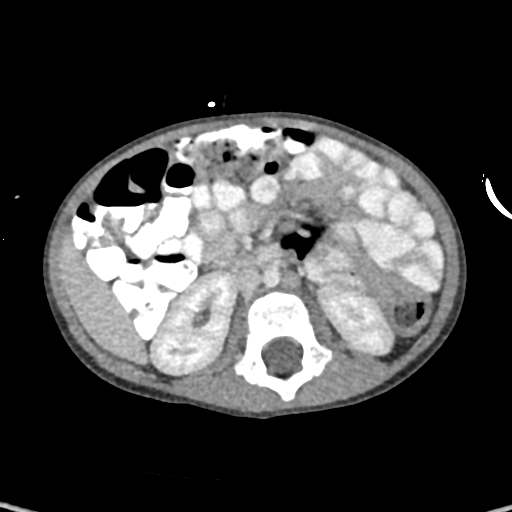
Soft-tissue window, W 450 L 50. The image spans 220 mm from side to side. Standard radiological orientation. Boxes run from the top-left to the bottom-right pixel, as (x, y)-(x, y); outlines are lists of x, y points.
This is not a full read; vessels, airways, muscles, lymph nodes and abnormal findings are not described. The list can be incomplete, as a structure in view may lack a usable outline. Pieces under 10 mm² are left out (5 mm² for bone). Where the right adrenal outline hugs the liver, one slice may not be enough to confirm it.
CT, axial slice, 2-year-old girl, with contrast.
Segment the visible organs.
- Liver: outline (66, 232) (74, 248) (111, 294) (141, 340) (147, 360) (144, 364) (129, 361) (103, 349) (86, 329) (62, 285) (58, 270) (60, 248)
- Large intestine: outline (239, 123) (306, 128) (317, 132) (318, 137) (310, 149) (295, 154) (275, 175) (258, 175) (244, 185) (218, 178) (192, 187) (182, 249) (199, 273) (168, 305) (145, 341) (116, 297) (74, 245) (70, 230) (72, 214) (91, 187) (121, 158) (160, 142); (270, 207)-(330, 263); (386, 298)-(435, 336)
- Right kidney: outline (210, 275) (227, 276) (236, 285) (236, 297) (221, 351) (211, 364) (200, 370) (183, 375) (164, 373) (150, 359) (153, 336) (171, 305) (192, 283)
- Small intestine: outline (322, 136) (353, 144) (384, 163) (420, 198) (433, 219) (444, 255) (443, 278) (436, 293) (382, 301) (367, 291) (335, 281) (313, 283) (304, 266) (334, 227) (329, 214) (318, 204) (307, 204) (275, 216) (255, 233) (242, 235) (236, 252) (229, 259) (202, 263) (189, 257) (184, 243) (191, 225) (192, 192) (196, 186) (218, 180) (244, 188) (258, 178) (276, 178) (296, 156) (311, 151); (270, 244)-(284, 257)
- Duodenum: outline (263, 244) (266, 244) (271, 251) (271, 255) (267, 261) (257, 265) (243, 268) (225, 268) (230, 261) (248, 255)
- Left kidney: outline (329, 284) (358, 290) (371, 296) (378, 303) (394, 333) (394, 343) (390, 351) (380, 355) (368, 355) (355, 350) (346, 341) (318, 301) (317, 290)
- Bones: outline (272, 292) (292, 294) (299, 298) (307, 311) (316, 341) (331, 352) (331, 358) (321, 372) (304, 382) (295, 391) (293, 398) (287, 401) (271, 388) (250, 383) (243, 375) (236, 373) (235, 369) (246, 351) (250, 332) (248, 311) (257, 299) with a hole (284, 335) (291, 336) (303, 347) (303, 368) (286, 381) (268, 375) (260, 355) (266, 342)
- Skin surface: outline (218, 112) (295, 114) (344, 124) (402, 154) (442, 194) (461, 234) (466, 262) (465, 292) (457, 319) (443, 343) (403, 381) (371, 398) (342, 407) (275, 417) (243, 417) (123, 390) (96, 375) (69, 347) (50, 309) (43, 279) (44, 246) (62, 203) (88, 173) (139, 140) (172, 124)